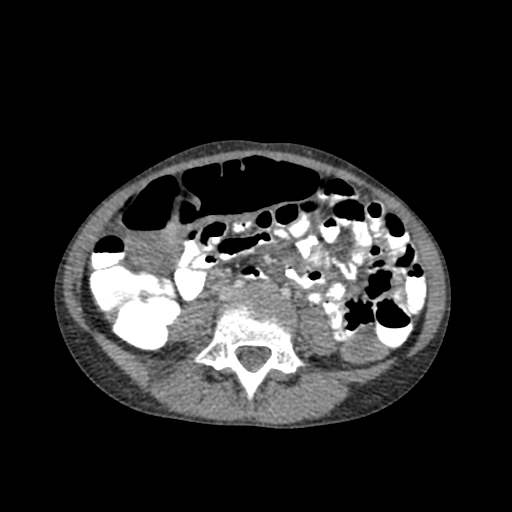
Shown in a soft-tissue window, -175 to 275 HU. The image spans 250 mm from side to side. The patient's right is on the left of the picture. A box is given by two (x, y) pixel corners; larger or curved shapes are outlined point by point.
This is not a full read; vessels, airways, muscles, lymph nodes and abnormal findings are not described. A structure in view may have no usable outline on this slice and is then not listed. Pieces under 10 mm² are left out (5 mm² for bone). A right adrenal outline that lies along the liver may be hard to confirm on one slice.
CT, axial slice, girl aged 8, with intravenous contrast.
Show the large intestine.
Outline (251, 153) (274, 154) (312, 166) (323, 173) (325, 185) (318, 194) (304, 200) (285, 202) (234, 219) (207, 219) (189, 229) (173, 274) (179, 313) (169, 328) (165, 343) (159, 348) (147, 349) (118, 336) (105, 324) (94, 305) (87, 282) (87, 263) (94, 241) (119, 203) (132, 190) (161, 173); (338, 326)-(389, 366).
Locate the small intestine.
Outline (331, 175) (340, 176) (376, 200) (384, 201) (392, 212) (404, 219) (411, 233) (423, 265) (427, 289) (413, 333) (404, 344) (389, 346) (380, 338) (374, 323) (361, 325) (337, 338) (326, 314) (319, 307) (300, 301) (290, 287) (271, 279) (242, 279) (229, 265) (215, 268) (204, 290) (194, 300) (182, 296) (177, 286) (176, 270) (191, 230) (211, 221) (244, 220) (279, 207) (313, 200) (324, 193).
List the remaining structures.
Bones: outline (244, 308) (248, 312) (247, 316) (252, 320) (260, 323) (268, 321) (282, 328) (289, 335) (293, 352) (302, 364) (288, 373) (270, 368) (251, 396) (248, 395) (233, 368) (226, 366) (216, 369) (212, 365) (195, 360) (214, 339) (218, 323) (224, 314) (227, 311) with a hole (239, 345) (265, 345) (272, 354) (257, 371) (249, 372) (234, 354) (234, 350)
Skin surface: outline (228, 140) (298, 144) (332, 154) (391, 191) (421, 220) (435, 239) (450, 283) (447, 326) (426, 372) (393, 403) (357, 419) (304, 428) (203, 424) (155, 416) (128, 407) (101, 390) (76, 363) (58, 325) (54, 287) (62, 256) (80, 225) (102, 201) (168, 158) (196, 146)